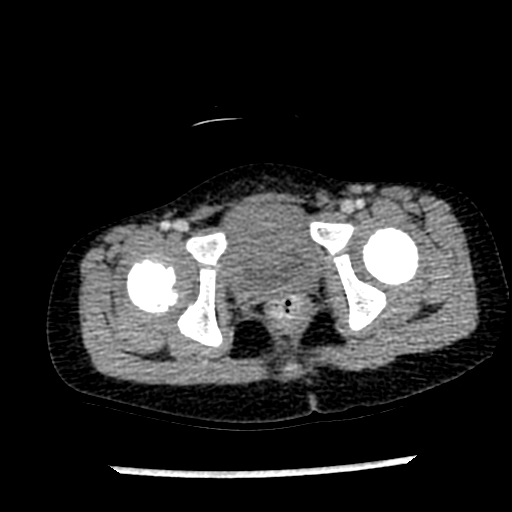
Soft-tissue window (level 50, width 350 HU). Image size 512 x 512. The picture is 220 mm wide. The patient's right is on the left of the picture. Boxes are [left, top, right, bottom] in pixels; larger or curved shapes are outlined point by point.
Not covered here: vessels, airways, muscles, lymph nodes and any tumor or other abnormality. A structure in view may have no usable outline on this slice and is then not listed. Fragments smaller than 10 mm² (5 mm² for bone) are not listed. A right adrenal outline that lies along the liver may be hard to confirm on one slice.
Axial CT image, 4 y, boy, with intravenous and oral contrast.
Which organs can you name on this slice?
Right femoral head, urinary bladder, rectum and left femoral head.
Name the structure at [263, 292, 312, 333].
Rectum.
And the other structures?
Right femoral head: [125, 258, 179, 313]
Urinary bladder: outline 249,204 287,204 305,213 308,232 319,247 316,290 290,288 257,304 237,303 221,269 229,241 225,222 228,216
Left femoral head: outline 388,225 395,226 406,232 414,240 418,249 417,264 413,277 409,281 398,285 376,279 367,269 362,256 364,245 370,234 377,228
Other bones: outline 202,269 215,271 214,315 222,338 217,346 206,345 185,335 181,332 177,324 178,320 188,307 193,305 198,298 200,292 200,271; [186, 233, 226, 265]; [310, 222, 353, 254]; outline 344,254 347,255 351,268 357,279 379,290 385,296 385,305 378,314 369,323 357,330 350,327 348,321 350,312 347,294 334,261 334,258
Skin surface: outline 252,163 290,164 349,180 436,182 450,186 469,198 485,218 510,279 510,302 488,355 458,378 398,401 261,424 216,423 175,417 99,399 70,387 53,365 46,333 52,283 69,249 96,228 163,204 225,170